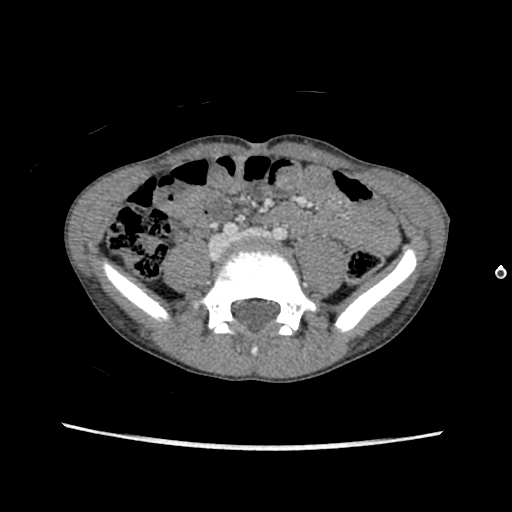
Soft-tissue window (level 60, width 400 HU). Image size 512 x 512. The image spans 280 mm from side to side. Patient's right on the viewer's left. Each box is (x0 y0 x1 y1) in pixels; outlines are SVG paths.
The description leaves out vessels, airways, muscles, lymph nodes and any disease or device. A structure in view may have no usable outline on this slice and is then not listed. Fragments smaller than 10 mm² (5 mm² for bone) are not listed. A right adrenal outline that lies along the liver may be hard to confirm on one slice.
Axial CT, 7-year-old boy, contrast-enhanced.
Outlined structures:
Small intestine: outline M234 153L273 154L307 160L359 179L373 189L393 212L400 229L399 242L390 254L384 255L375 248L347 245L330 236L293 238L286 223L274 225L252 221L259 205L254 199L241 194L233 198L234 214L231 219L215 220L210 224L208 235L197 236L175 213L158 205L126 200L138 185L162 169L197 158Z
Large intestine: outline M123 203L163 210L181 221L187 229V236L169 252L161 276L154 281H145L133 275L119 258L106 248L108 224L116 209Z; outline M354 248H365L374 251L383 256L385 258V261L382 266L371 277L357 285H349L344 279V259L346 253Z
Skeleton: outline M106 265L113 268L139 288L147 296L157 302L165 311L166 316L164 318L160 316L154 317L132 302L113 284L108 277L105 269Z; outline M245 252L281 258L295 274L304 296L314 304V310L305 309L302 312L297 329H293L289 335L279 332L284 325L277 321L280 305L262 297L237 299L230 304L232 319L224 322L229 331L217 333L210 328V312L204 299L219 278H230L223 275L226 266Z; outline M407 250H410L415 257V266L413 270L401 282L376 302L353 327L344 331L338 327L336 322L346 308L364 292L387 276L397 266Z
Outer skin contour: outline M287 134L317 138L362 160L399 170L425 185L442 203L448 218L445 253L433 287L414 317L396 336L371 353L322 375L284 383L231 381L192 373L143 351L120 336L91 302L66 252L64 227L76 197L101 175L189 140L229 135L263 141Z